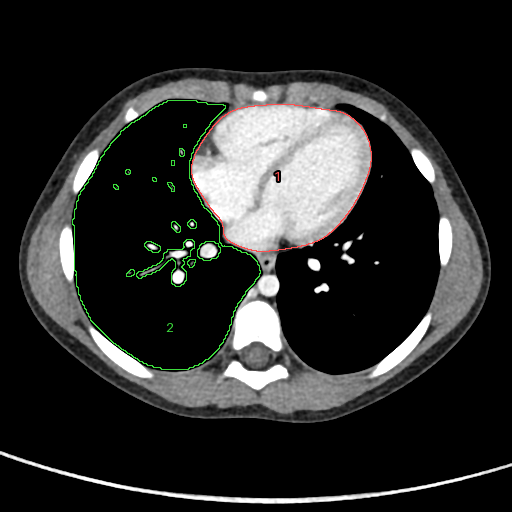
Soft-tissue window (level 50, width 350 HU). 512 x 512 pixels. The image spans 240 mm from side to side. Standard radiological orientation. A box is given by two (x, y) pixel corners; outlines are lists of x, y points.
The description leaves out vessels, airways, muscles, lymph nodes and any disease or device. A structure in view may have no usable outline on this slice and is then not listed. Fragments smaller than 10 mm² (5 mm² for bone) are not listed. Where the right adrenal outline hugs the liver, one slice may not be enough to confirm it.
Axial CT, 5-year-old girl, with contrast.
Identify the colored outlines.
1: heart
2: right lung
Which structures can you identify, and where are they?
[{"structure": "right lung", "location": ["outline (167, 100) (225, 105) (194, 147) (189, 161) (189, 177) (201, 203) (219, 225) (221, 244) (250, 254) (260, 270) (259, 276) (237, 304) (219, 348) (208, 359) (188, 369) (161, 369) (147, 365) (113, 343) (90, 320) (78, 294) (74, 270) (72, 219) (80, 191) (120, 131) with a hole (187, 239) (194, 242) (194, 247) (182, 260) (181, 267) (186, 272) (182, 284) (176, 286) (171, 282) (175, 268) (172, 258) (150, 274) (140, 278) (136, 275) (159, 263) (168, 249) (182, 249) with a hole (147, 241) (160, 249) (157, 252) (149, 250) (144, 245) with a hole (206, 241) (218, 244) (220, 251) (215, 258) (204, 260) (197, 255) (199, 246)"]},
{"structure": "heart", "location": ["outline (266, 104) (302, 105) (349, 115) (367, 136) (371, 161) (353, 206) (326, 236) (297, 247) (256, 251) (225, 238) (221, 221) (193, 181) (191, 164) (200, 143) (222, 116) (237, 108)"]},
{"structure": "spinal canal", "location": ["(244, 343)-(269, 369)"]},
{"structure": "esophagus", "location": ["(260, 255)-(274, 270)"]},
{"structure": "left lung", "location": ["outline (346, 106) (384, 124) (403, 145) (429, 185) (437, 209) (439, 266) (425, 312) (398, 345) (362, 369) (329, 373) (307, 363) (294, 350) (284, 332) (278, 308) (280, 278) (276, 263) (281, 254) (312, 248) (332, 235) (346, 221) (364, 192) (374, 160) (372, 142) (363, 123) with a hole (363, 230) (366, 231) (364, 238) (356, 241) (348, 251) (356, 259) (349, 266) (339, 259) (339, 249) (331, 245) (335, 241) (350, 239) with a hole (307, 257) (316, 257) (322, 268) (318, 272) (310, 270) (305, 265) with a hole (321, 281) (326, 281) (330, 290) (326, 294) (315, 294) (313, 288)"]},
{"structure": "bones", "location": ["(59, 228)-(73, 279)", "outline (93, 151) (97, 153) (97, 159) (95, 164) (83, 184) (78, 190) (75, 191) (73, 188) (73, 182) (77, 171) (86, 156)", "outline (91, 329) (99, 333) (118, 349) (135, 360) (151, 375) (149, 377) (141, 377) (129, 372) (118, 365) (106, 355) (96, 343) (90, 330)", "(126, 108)-(137, 120)", "outline (235, 361) (238, 362) (244, 369) (248, 371) (264, 372) (274, 366) (279, 365) (285, 368) (287, 375) (285, 377) (281, 377) (273, 381) (270, 381) (259, 389) (256, 389) (236, 377) (225, 375) (225, 371) (228, 366)", "(233, 301)-(281, 350)", "(254, 91)-(265, 100)", "outline (428, 315) (430, 318) (427, 327) (413, 349) (402, 360) (387, 371) (377, 375) (373, 375) (378, 365) (398, 347)", "(412, 150)-(434, 181)", "(439, 218)-(452, 264)"]},
{"structure": "skin surface", "location": ["outline (194, 67) (246, 71) (315, 69) (350, 74) (395, 96) (429, 129) (450, 160) (475, 208) (490, 257) (489, 286) (479, 313) (459, 341) (435, 364) (387, 396) (333, 419) (302, 423) (252, 418) (209, 419) (171, 413) (126, 393) (89, 369) (46, 331) (28, 304) (19, 274) (22, 235) (44, 186) (81, 128) (114, 95) (152, 74)"]}]